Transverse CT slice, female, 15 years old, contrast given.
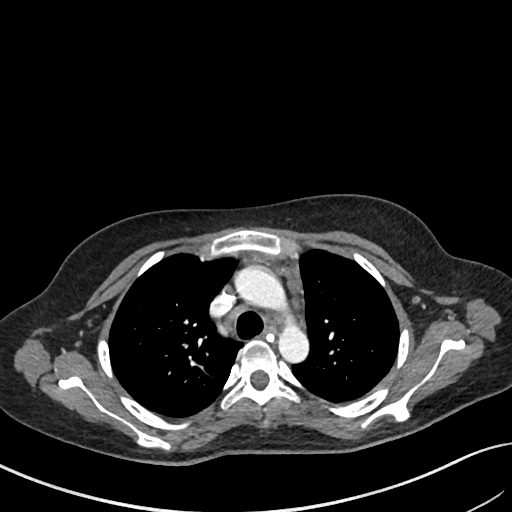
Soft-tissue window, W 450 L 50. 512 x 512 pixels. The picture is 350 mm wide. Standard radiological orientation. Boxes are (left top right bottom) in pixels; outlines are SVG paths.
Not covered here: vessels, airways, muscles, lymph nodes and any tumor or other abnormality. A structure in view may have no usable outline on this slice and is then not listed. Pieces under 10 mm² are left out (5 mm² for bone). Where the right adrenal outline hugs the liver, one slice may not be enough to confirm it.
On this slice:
The right lung is at outline M176 253L193 254L202 261L222 257L236 260L231 277L209 304V315L222 336L231 335L238 317L247 311L255 312L263 323L261 331L238 350L215 400L201 411L179 418L144 407L122 387L114 375L108 346L112 321L130 286L153 265Z; area 77.4 cm². Vertebral canal: outline M257 369L263 370L268 374L269 377L268 384L264 388L259 390L255 389L251 385L249 380L250 375Z. Esophagus: outline M268 325L274 327L278 332V340L274 344H270L261 339V336Z; area 1.2 cm². Left lung at outline M314 248L349 258L370 274L387 293L399 324L397 353L390 370L367 393L350 401L333 402L315 395L292 372V366L303 361L309 351L298 261L304 251Z; area 56.4 cm². The bone is at outline M72 376H77L94 399L108 412L125 420L141 432L166 442L169 444V448L166 449L158 445H141L138 443L139 436L129 425L100 410L92 398L79 386H72L65 389L59 386L58 382L61 379H67Z; outline M102 341L106 343L108 348L109 365L111 370L110 377L104 371L98 356V346Z; outline M123 397L134 401L167 424L186 425L179 429H164L145 423L138 419L123 404L121 400Z; outline M158 252L163 253L162 257L158 261L150 265L140 274H138L141 267L153 255Z; outline M243 230L265 232L267 234L277 236L280 239V251L274 254L259 249H238L235 251L220 252L215 254L212 253V243L216 239Z; outline M254 340H259L269 347L278 365L282 361L288 367L299 385L288 381L280 374L277 375V378L295 394L298 400L283 396H273L264 403L259 404L249 397H241L231 403L233 398L231 395L222 407V401L241 380L240 376L231 385L224 388L232 367L236 364L239 368L242 364L239 352L249 342Z with a hole M256 369L264 370L269 376L268 385L261 391L254 389L249 382L250 374Z; outline M383 389L387 390L385 397L374 408L360 415L354 417H345L333 412L330 409L348 406L365 399L373 393Z; outline M354 254H358L365 258L377 270L383 279L384 283L382 284L364 268L354 258Z; outline M446 339L454 341L463 340L464 346L459 350H447L438 361L434 372L413 391L405 405L409 415L405 419L399 421L393 414L385 413L375 417L365 427H362V424L369 417L380 409L401 399L413 387L424 379L436 363L440 354L441 344Z; outline M404 330H406L408 333V351L405 360L398 367L400 336Z. The body surface (skin) is at outline M326 194H358L393 202L418 217L449 253L485 264L511 277L510 389L478 401L420 431L350 453H242L173 466L137 463L83 449L27 427L1 411L0 319L40 293L67 256L87 237L114 222L148 212L245 208Z.